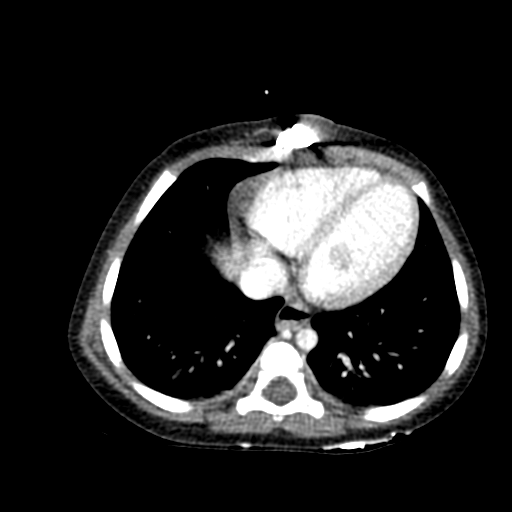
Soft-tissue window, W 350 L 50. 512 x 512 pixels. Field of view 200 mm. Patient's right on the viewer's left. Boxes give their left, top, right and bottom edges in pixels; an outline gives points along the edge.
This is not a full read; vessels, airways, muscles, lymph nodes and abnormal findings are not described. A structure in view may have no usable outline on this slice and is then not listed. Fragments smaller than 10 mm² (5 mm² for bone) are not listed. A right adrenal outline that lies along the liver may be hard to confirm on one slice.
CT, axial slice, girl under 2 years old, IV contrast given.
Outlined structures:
Right lung at outline (209, 158) (272, 164) (270, 169) (242, 179) (231, 189) (226, 202) (226, 228) (219, 238) (209, 241) (207, 253) (219, 273) (245, 296) (255, 300) (281, 298) (286, 316) (275, 321) (275, 333) (233, 386) (207, 396) (181, 398) (150, 387) (126, 365) (111, 324) (111, 303) (125, 253) (143, 220) (183, 171). The liver is at left=215, top=246, right=242, bottom=279. Heart: outline (330, 164) (366, 166) (400, 179) (414, 195) (417, 228) (408, 254) (379, 287) (347, 305) (312, 308) (284, 297) (263, 278) (242, 247) (235, 211) (240, 195) (262, 178) (287, 170). Spinal canal at left=269, top=380, right=292, bottom=402. Esophagus at outline (288, 303) (306, 308) (310, 311) (310, 319) (305, 325) (295, 328) (282, 327) (276, 324) (275, 318) (278, 311) (285, 304). The left lung is at outline (422, 204) (435, 224) (449, 260) (459, 312) (457, 334) (441, 370) (420, 391) (394, 400) (374, 399) (353, 383) (342, 390) (325, 387) (308, 362) (308, 356) (320, 341) (313, 319) (321, 314) (347, 312) (357, 318) (360, 316) (358, 308) (388, 285) (412, 254) (420, 229) with a hole (343, 348) (354, 364) (360, 359) (367, 364) (371, 379) (339, 376) (341, 364) (335, 355) with a hole (389, 350) (402, 355) (399, 360) (404, 365) (402, 370) (396, 367) (397, 360) (386, 354). The bones are at left=101, top=320, right=120, bottom=366; left=103, top=258, right=119, bottom=303; outline (135, 383) (171, 398) (186, 402) (190, 408) (182, 412) (174, 412) (164, 409) (144, 397) (134, 387); outline (271, 342) (276, 344) (284, 342) (302, 357) (302, 365) (297, 371) (303, 375) (303, 382) (309, 397) (321, 404) (323, 413) (320, 417) (317, 418) (300, 411) (284, 414) (281, 419) (275, 419) (272, 413) (257, 409) (249, 410) (244, 414) (238, 412) (237, 403) (240, 399) (247, 397) (254, 389) (258, 374) (262, 369) (260, 358) with a hole (277, 375) (286, 376) (298, 391) (298, 395) (294, 400) (280, 407) (265, 400) (260, 395) (261, 389); outline (415, 398) (423, 398) (423, 400) (414, 408) (395, 418) (385, 421) (374, 421) (367, 419) (365, 417) (367, 413) (372, 409) (398, 404); left=446, top=334, right=467, bottom=373; left=453, top=260, right=467, bottom=307. The skin surface is at outline (282, 114) (330, 120) (378, 134) (413, 152) (433, 171) (461, 220) (483, 277) (488, 308) (483, 358) (471, 383) (449, 409) (385, 447) (357, 440) (343, 443) (334, 454) (177, 447) (123, 418) (83, 378) (70, 355) (66, 339) (74, 299) (88, 260) (111, 213) (132, 180) (156, 154) (172, 141) (196, 130).